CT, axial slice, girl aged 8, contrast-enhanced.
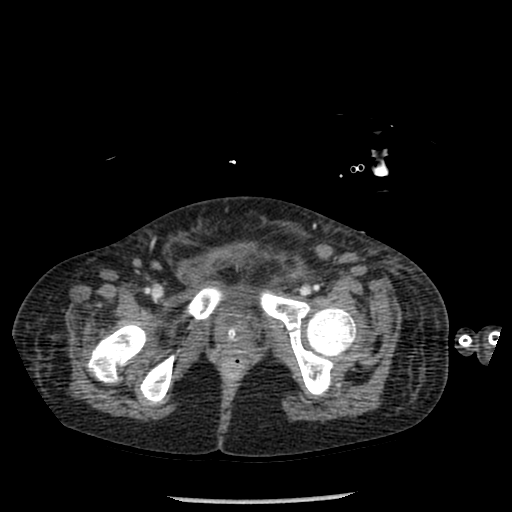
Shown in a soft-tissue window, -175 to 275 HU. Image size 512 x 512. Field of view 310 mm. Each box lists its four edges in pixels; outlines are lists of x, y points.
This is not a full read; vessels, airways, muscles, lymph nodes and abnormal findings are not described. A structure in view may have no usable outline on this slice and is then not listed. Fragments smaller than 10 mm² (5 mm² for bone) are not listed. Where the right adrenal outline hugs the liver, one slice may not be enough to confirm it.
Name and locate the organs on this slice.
[{"structure": "right proximal femur", "location": ["outline (129, 325) (138, 326) (143, 331) (145, 336) (143, 346) (134, 355) (115, 368) (118, 381) (112, 383) (99, 381) (89, 371) (89, 359) (92, 352) (107, 336) (116, 330)"]},
{"structure": "left proximal femur", "location": ["left=308, top=308, right=356, bottom=354"]},
{"structure": "other bones", "location": ["outline (171, 356) (173, 356) (173, 361) (170, 383) (168, 388) (164, 396) (160, 400) (152, 401) (143, 394) (140, 388) (141, 385) (146, 376) (154, 368)", "left=189, top=288, right=220, bottom=319", "outline (265, 293) (303, 302) (309, 307) (306, 314) (300, 319) (299, 330) (302, 347) (332, 363) (329, 371) (329, 384) (321, 393) (314, 394) (306, 387) (291, 346) (290, 331) (280, 319) (269, 315) (262, 306) (261, 298)"]},
{"structure": "outer skin contour", "location": ["outline (230, 196) (274, 198) (302, 206) (388, 245) (425, 273) (443, 300) (455, 343) (443, 391) (422, 420) (402, 432) (372, 441) (299, 455) (254, 458) (221, 453) (174, 455) (135, 449) (76, 431) (53, 411) (32, 379) (14, 337) (18, 310) (36, 282) (64, 260) (113, 243) (177, 208)"]}]